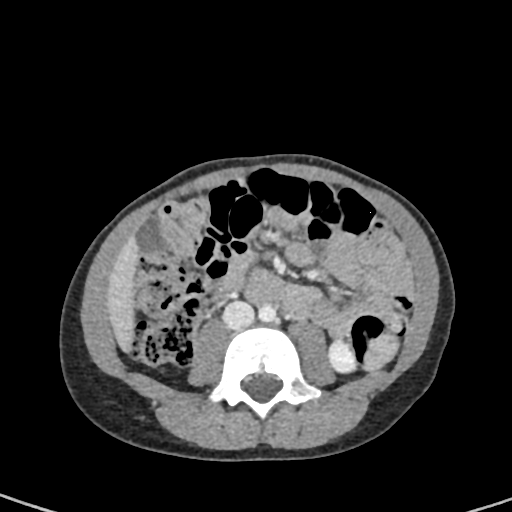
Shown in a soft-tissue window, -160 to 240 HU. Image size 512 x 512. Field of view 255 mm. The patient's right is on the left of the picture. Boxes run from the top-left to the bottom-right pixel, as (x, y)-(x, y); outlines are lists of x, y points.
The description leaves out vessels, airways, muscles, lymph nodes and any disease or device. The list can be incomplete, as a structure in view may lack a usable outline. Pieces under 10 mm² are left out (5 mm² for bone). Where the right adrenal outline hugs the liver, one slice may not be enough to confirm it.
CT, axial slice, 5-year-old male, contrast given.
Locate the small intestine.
Outline (263, 167) (348, 186) (358, 192) (378, 211) (365, 230) (366, 239) (372, 244) (379, 244) (391, 231) (396, 233) (411, 262) (414, 292) (393, 292) (391, 309) (385, 315) (373, 312) (355, 315) (347, 324) (344, 340) (333, 339) (327, 329) (316, 323) (295, 321) (287, 313) (279, 312) (273, 304) (252, 303) (236, 289) (210, 305) (207, 301) (206, 270) (194, 262) (195, 251) (208, 227) (210, 207) (207, 193) (213, 186) with a hole (263, 219) (290, 232) (304, 224) (308, 233) (306, 242) (283, 237) (277, 240) (279, 246) (286, 248) (285, 257) (297, 267) (328, 270) (357, 289) (359, 298) (347, 303) (331, 302) (314, 286) (288, 284) (261, 268) (256, 263) (270, 259) (275, 252) (274, 248) (259, 252) (250, 246).
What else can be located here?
- Liver: (108, 237)-(137, 351)
- Gallbladder: (136, 216)-(163, 252)
- Large intestine: outline (201, 195) (207, 203) (206, 228) (193, 250) (192, 262) (204, 272) (207, 307) (198, 329) (197, 351) (186, 366) (165, 362) (152, 367) (133, 358) (135, 315) (131, 290) (134, 269) (140, 254) (161, 252) (166, 246) (157, 211) (159, 208) (168, 201) (183, 202); outline (397, 293) (409, 293) (413, 298) (413, 310) (399, 350) (391, 361) (379, 369) (365, 370) (359, 364) (348, 341) (348, 327) (351, 321) (361, 314) (387, 316) (393, 308) (392, 297); (367, 218)-(389, 242)
- Left kidney: (328, 339)-(355, 373)
- Bones: outline (255, 328) (277, 330) (289, 339) (297, 354) (301, 377) (320, 392) (317, 397) (296, 404) (286, 400) (278, 401) (263, 417) (244, 401) (230, 405) (224, 397) (216, 401) (211, 398) (222, 378) (228, 346) (238, 334) with a hole (260, 362) (264, 364) (267, 372) (275, 373) (283, 381) (281, 390) (264, 404) (254, 401) (239, 386) (244, 376) (259, 370)
- Skin surface: outline (280, 154) (326, 158) (381, 182) (412, 203) (432, 227) (449, 264) (454, 309) (447, 343) (430, 385) (386, 431) (357, 447) (322, 457) (256, 461) (192, 459) (136, 447) (106, 433) (74, 402) (64, 380) (59, 354) (64, 299) (86, 250) (125, 206) (182, 170) (217, 159)